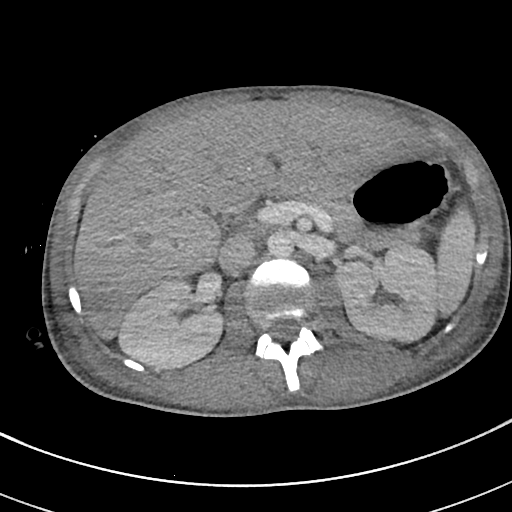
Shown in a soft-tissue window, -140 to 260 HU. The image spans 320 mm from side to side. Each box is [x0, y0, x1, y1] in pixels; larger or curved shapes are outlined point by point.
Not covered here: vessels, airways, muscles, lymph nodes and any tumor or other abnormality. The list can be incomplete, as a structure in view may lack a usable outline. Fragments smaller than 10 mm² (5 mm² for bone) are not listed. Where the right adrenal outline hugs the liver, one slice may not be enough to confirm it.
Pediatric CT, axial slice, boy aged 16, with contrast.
Structures:
Liver: outline 258,101 323,104 392,116 423,128 430,135 435,149 428,155 387,163 360,180 345,195 326,201 261,195 243,210 217,215 215,220 220,240 210,265 200,272 160,279 127,308 115,334 109,340 101,338 88,320 75,274 82,219 95,186 124,150 146,136 204,112; area 150.0 cm²
Spleen: outline 462,204 465,204 469,209 474,224 471,272 463,298 457,307 445,317 439,312 439,245 451,214; area 12.2 cm²
Stomach: outline 416,158 432,159 446,168 452,183 452,194 447,204 432,217 411,225 393,229 365,225 356,215 350,200 354,190 379,170; area 21.4 cm²
Pancreas: outline 331,201 347,203 352,208 356,218 367,228 380,231 411,228 419,232 421,240 416,244 406,240 397,240 393,241 387,247 376,251 341,242 336,239 332,219 323,207 325,203; area 8.5 cm²
Right kidney: outline 167,279 184,280 192,289 174,310 178,321 191,315 218,312 222,317 222,329 214,346 198,360 179,368 157,369 122,351 119,329 129,309 151,288; area 24.3 cm²
Left kidney: outline 396,242 405,242 425,251 431,257 436,273 434,322 423,336 412,341 378,339 358,330 347,315 336,275 340,264 360,262 373,277 371,299 378,305 400,307 404,295 385,261 388,249; area 26.1 cm²
Bone: [70, 288, 80, 311]; [124, 360, 143, 370]; [252, 258, 309, 286]; outline 304,327 312,333 320,345 320,348 309,354 301,355 297,359 296,374 299,386 297,389 290,390 281,363 277,359 266,359 257,355 257,344 259,338 263,334 267,334 271,341 278,344 287,354 290,351 292,343 299,337 300,331; [285, 309, 301, 315]; [476, 253, 485, 263]
Body surface (skin): outline 298,84 345,86 412,102 452,122 475,145 493,174 510,214 510,302 490,340 462,367 431,385 393,399 349,409 292,409 243,417 204,417 110,399 83,385 53,349 42,309 42,265 48,227 60,190 76,163 111,131 177,98 236,86